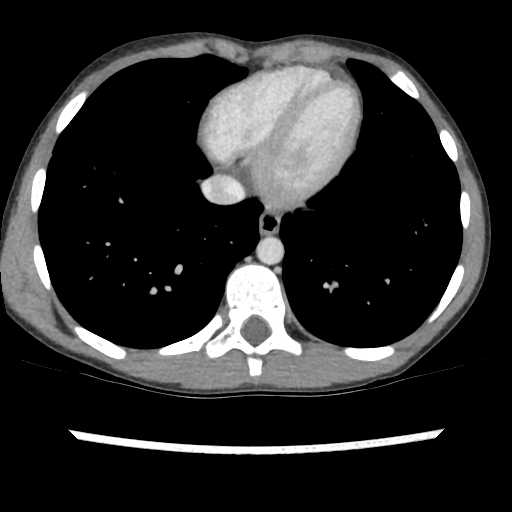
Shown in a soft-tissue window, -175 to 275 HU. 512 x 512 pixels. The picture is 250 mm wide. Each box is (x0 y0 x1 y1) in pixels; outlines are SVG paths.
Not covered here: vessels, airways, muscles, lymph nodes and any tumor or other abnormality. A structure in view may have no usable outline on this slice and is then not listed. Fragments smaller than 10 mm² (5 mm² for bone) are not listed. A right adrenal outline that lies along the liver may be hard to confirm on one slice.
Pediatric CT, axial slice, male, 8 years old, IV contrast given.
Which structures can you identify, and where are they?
[{"structure": "spinal canal", "location": ["(241 317 269 345)"]},
{"structure": "right lung", "location": ["outline M205 54L243 68L246 73L218 89L199 115L193 143L209 165L210 172L205 177H197L193 183L203 198L216 206H233L245 200H256L262 207L257 216V242L225 276L217 307L198 331L158 347H131L115 343L85 327L64 306L50 278L38 228L48 165L60 135L109 78L147 60H185Z with a hole M180 262L184 270L175 276L173 267Z"]},
{"structure": "left lung", "location": ["outline M350 60H359L376 68L424 110L443 151L455 168L459 182L461 246L439 300L410 333L373 347L339 345L307 329L290 304L283 276L286 248L280 236L282 219L296 212H314L311 203L340 177L358 150L364 121V96L348 66Z with a hole M333 277L340 283V288L330 295L321 285Z"]},
{"structure": "heart", "location": ["outline M286 65L321 68L333 78L349 82L359 101L360 122L355 145L336 174L299 204L272 210L263 204L249 169L240 164L214 166L202 149L198 135L204 112L217 94L262 70Z"]},
{"structure": "esophagus", "location": ["(260 212 278 235)"]},
{"structure": "skeleton", "location": ["(31 169 45 211)", "(33 246 49 288)", "outline M81 93L85 94L82 104L68 123L60 131H57L56 124L62 110L72 99Z", "outline M77 327H80L121 348L125 352V355L122 358H114L97 350L79 337L75 330V328Z", "outline M217 315L221 318V325L213 332L198 350L173 355H163L159 352L162 348L166 346L193 336L202 330Z", "outline M249 265L269 270L277 279L285 306L283 326L285 332L300 345V353L271 349L264 354L255 351L248 354L238 348H231L217 357H210L207 354L206 345L231 321V308L227 299L228 280L237 269Z with a hole M251 314L260 315L272 329L271 335L255 348L239 332L242 322Z", "(248 358 261 375)", "(345 346 393 360)", "(392 71 418 97)", "outline M460 265L463 268L464 272L456 292L444 309L434 319L430 321V318L437 309L456 268Z", "(440 130 457 160)", "(460 192 470 227)"]},
{"structure": "outer skin contour", "location": ["outline M188 32L246 40L315 34L346 38L381 48L414 69L456 125L477 168L487 199V267L479 291L464 315L403 372L355 389L320 395H178L150 389L66 357L29 334L6 310L1 301V211L26 149L41 122L71 82L104 54L143 38Z"]}]